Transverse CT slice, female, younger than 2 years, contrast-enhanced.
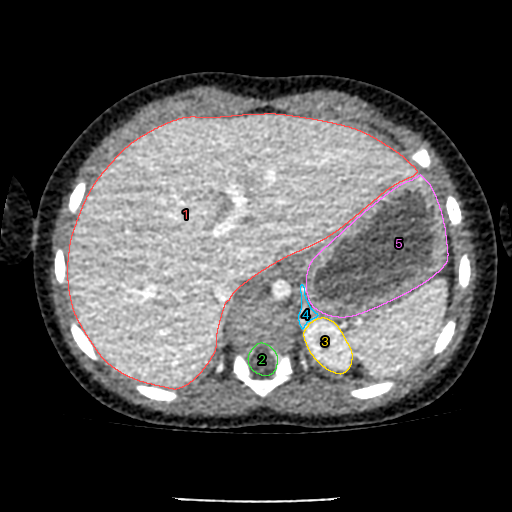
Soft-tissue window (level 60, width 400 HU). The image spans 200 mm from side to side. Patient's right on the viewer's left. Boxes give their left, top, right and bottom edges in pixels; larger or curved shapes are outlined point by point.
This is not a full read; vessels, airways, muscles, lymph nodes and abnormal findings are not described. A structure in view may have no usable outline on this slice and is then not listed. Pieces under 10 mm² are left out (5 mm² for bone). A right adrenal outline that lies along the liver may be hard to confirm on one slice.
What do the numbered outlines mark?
1: liver
2: spinal canal
3: left kidney
4: left adrenal gland
5: stomach
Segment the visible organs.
[{"structure": "liver", "location": ["outline (264, 113) (312, 118) (355, 128) (398, 152) (417, 172) (387, 189) (326, 238) (284, 257) (241, 285) (224, 305) (213, 355) (188, 384) (173, 389) (121, 373) (100, 356) (85, 334) (74, 314) (68, 290) (69, 244) (86, 196) (97, 178) (125, 147) (158, 126) (190, 116)"]},
{"structure": "right adrenal gland", "location": ["left=218, top=301, right=231, bottom=343"]},
{"structure": "spinal canal", "location": ["left=247, top=342, right=277, bottom=375"]},
{"structure": "left adrenal gland", "location": ["left=298, top=284, right=318, bottom=329"]},
{"structure": "left kidney", "location": ["left=303, top=317, right=352, bottom=374"]},
{"structure": "stomach", "location": ["outline (420, 174) (430, 184) (443, 218) (448, 253) (443, 267) (410, 291) (356, 315) (331, 316) (314, 308) (306, 292) (306, 274) (312, 259) (385, 194)"]},
{"structure": "spleen", "location": ["outline (438, 278) (445, 278) (447, 284) (445, 310) (439, 331) (429, 348) (416, 363) (401, 373) (385, 378) (373, 375) (354, 351) (345, 332)"]},
{"structure": "skeleton", "location": ["left=55, top=250, right=65, bottom=282", "left=69, top=182, right=85, bottom=212", "left=71, top=324, right=96, bottom=359", "left=137, top=385, right=176, bottom=401", "outline (238, 356) (240, 356) (246, 363) (249, 371) (249, 377) (252, 380) (273, 379) (276, 375) (278, 362) (276, 358) (277, 356) (281, 358) (288, 358) (291, 372) (286, 380) (262, 396) (256, 393) (248, 385) (246, 385) (234, 372) (234, 362)", "left=351, top=382, right=392, bottom=398", "left=412, top=149, right=430, bottom=167", "left=434, top=321, right=455, bottom=353", "left=447, top=199, right=459, bottom=221", "left=459, top=255, right=470, bottom=287"]},
{"structure": "outer skin contour", "location": ["outline (205, 71) (260, 76) (331, 75) (388, 90) (416, 106) (440, 127) (469, 165) (492, 206) (510, 220) (510, 257) (499, 270) (491, 310) (479, 343) (458, 378) (436, 400) (388, 423) (362, 429) (326, 432) (263, 426) (221, 432) (179, 431) (149, 425) (108, 408) (87, 392) (68, 370) (46, 329) (30, 274) (21, 266) (1, 264) (0, 240) (5, 210) (1, 206) (14, 194) (40, 188) (82, 131) (121, 98) (160, 80)"]}]